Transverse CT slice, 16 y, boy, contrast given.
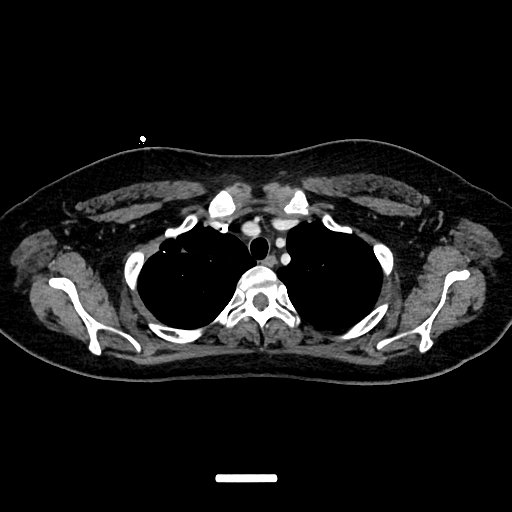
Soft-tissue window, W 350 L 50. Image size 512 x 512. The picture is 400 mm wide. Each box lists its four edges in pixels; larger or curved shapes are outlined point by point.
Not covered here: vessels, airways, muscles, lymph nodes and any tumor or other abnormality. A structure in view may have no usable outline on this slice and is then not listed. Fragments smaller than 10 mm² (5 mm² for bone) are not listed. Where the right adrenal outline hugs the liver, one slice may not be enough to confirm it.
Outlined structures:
Spinal canal: left=253, top=293, right=268, bottom=308
Right lung: outline (196, 226) (234, 236) (255, 263) (239, 276) (231, 298) (208, 323) (186, 329) (161, 321) (146, 306) (138, 290) (138, 280) (148, 259) (160, 251) (163, 243) (175, 240) with a hole (182, 247) (189, 253) (179, 254) (178, 252)
Left lung: outline (303, 222) (316, 222) (332, 232) (356, 236) (371, 249) (379, 264) (381, 285) (375, 302) (353, 323) (334, 329) (313, 325) (296, 310) (286, 285) (278, 276) (278, 270) (292, 260) (286, 248) (288, 233)
Esophagus: left=262, top=256, right=275, bottom=266
Bones: outline (62, 277) (67, 278) (74, 285) (78, 296) (78, 300) (84, 311) (88, 315) (98, 323) (104, 326) (114, 328) (130, 336) (139, 345) (139, 349) (138, 350) (123, 335) (110, 329) (105, 329) (101, 327) (98, 328) (95, 332) (95, 338) (99, 345) (100, 352) (98, 354) (93, 352) (89, 348) (90, 335) (86, 324) (76, 311) (71, 298) (64, 290) (52, 287) (49, 284) (49, 281) (52, 278); left=125, top=252, right=143, bottom=288; outline (150, 324) (177, 330) (199, 331) (199, 335) (191, 341) (174, 342) (159, 336) (152, 330); outline (189, 216) (193, 216) (196, 219) (194, 225) (191, 228) (175, 235) (167, 236) (165, 234) (166, 230) (168, 229) (174, 230) (178, 228); left=209, top=191, right=234, bottom=217; outline (256, 267) (269, 269) (276, 278) (274, 280) (265, 279) (253, 283) (250, 287) (265, 288) (273, 285) (276, 287) (283, 285) (294, 310) (288, 308) (277, 299) (275, 301) (294, 318) (293, 325) (288, 324) (277, 316) (269, 317) (263, 325) (260, 325) (250, 315) (240, 318) (229, 326) (216, 319) (234, 296) (241, 284) (243, 275) with a hole (259, 291) (262, 291) (269, 300) (268, 306) (263, 311) (259, 311) (252, 303) (253, 296) with a hole (244, 297) (246, 301) (228, 316) (228, 311) (240, 303); left=284, top=191, right=307, bottom=214; outline (325, 216) (329, 216) (340, 227) (348, 227) (351, 231) (347, 232) (329, 228) (324, 224) (323, 221); outline (383, 305) (387, 306) (385, 312) (370, 329) (355, 337) (344, 337) (358, 323) (374, 310); left=374, top=245, right=392, bottom=273; outline (462, 270) (467, 270) (469, 272) (469, 275) (464, 280) (457, 279) (453, 281) (448, 286) (445, 293) (444, 302) (431, 322) (431, 326) (429, 329) (429, 338) (432, 343) (428, 348) (423, 351) (420, 350) (422, 335) (419, 332) (407, 333) (405, 335) (393, 339) (379, 348) (378, 347) (378, 344) (381, 341) (393, 338) (397, 335) (406, 332) (410, 332) (420, 326) (438, 306) (443, 292) (445, 277) (451, 271)
Skin surface: outline (351, 138) (377, 140) (416, 152) (511, 205) (511, 326) (480, 355) (440, 375) (386, 385) (347, 385) (274, 376) (117, 381) (57, 367) (0, 334) (1, 213) (55, 180) (107, 156) (149, 146) (183, 148) (213, 155) (274, 155)